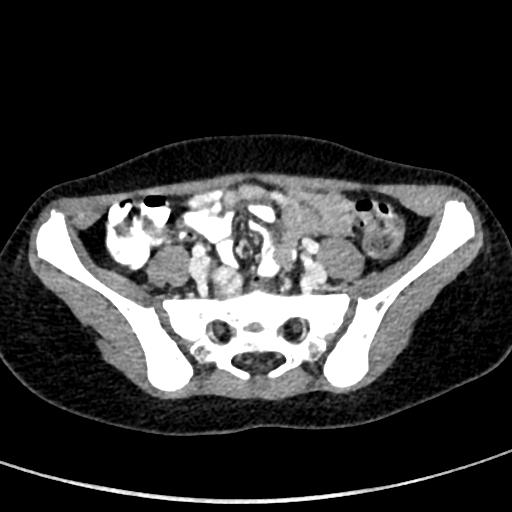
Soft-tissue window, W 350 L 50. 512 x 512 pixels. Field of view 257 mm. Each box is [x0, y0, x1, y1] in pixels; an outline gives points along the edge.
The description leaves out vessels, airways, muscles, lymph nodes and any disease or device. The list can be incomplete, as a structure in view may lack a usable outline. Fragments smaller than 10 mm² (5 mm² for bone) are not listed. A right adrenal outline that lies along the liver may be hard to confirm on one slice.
Pediatric CT, axial slice, 9-year-old female, contrast given.
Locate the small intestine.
Outline 244,183 279,191 341,192 353,202 352,224 357,234 352,237 305,235 297,243 296,260 286,263 275,276 264,276 257,269 262,235 248,227 250,212 241,208 233,215 231,227 234,233 232,251 244,282 237,295 219,297 214,294 211,280 213,270 222,262 216,248 201,235 191,241 175,239 172,224 186,209 182,204 185,196.
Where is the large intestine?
Outline 149,194 165,194 169,199 170,237 161,245 152,247 145,264 133,271 128,265 117,262 107,252 105,222 108,209 116,201; [249, 272, 273, 288]; outline 361,196 388,202 402,212 406,221 406,227 401,245 395,256 388,259 375,259 368,256 362,249 362,234 354,225 354,203.
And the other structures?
Skeleton: outline 52,210 63,215 72,247 80,263 91,275 130,301 144,308 153,308 160,326 191,366 192,374 186,384 173,391 153,385 148,379 143,348 118,308 102,293 38,255 37,235 51,217; outline 255,291 285,297 305,293 346,294 349,301 338,328 323,337 325,348 318,349 311,341 307,347 308,358 278,376 270,377 269,374 286,362 281,352 252,349 236,353 230,363 246,372 246,379 219,368 214,360 206,360 211,352 204,345 199,345 192,353 190,348 195,342 174,330 163,306 165,300 223,301 with a hole 292,316 306,318 310,323 307,337 298,345 276,335 278,326 with a hole 215,318 226,321 237,330 237,335 222,346 213,344 205,334 205,325; outline 449,201 464,204 473,221 473,235 398,293 384,312 372,338 368,349 368,368 364,375 349,386 333,385 324,374 324,365 353,321 358,299 373,297 400,279 422,259 436,236 445,205
Outer skin contour: outline 242,133 290,133 323,138 385,159 448,172 469,184 510,234 510,357 485,375 411,409 373,423 338,429 265,427 205,437 155,436 76,417 30,392 1,365 0,250 1,243 32,203 60,183 93,174 165,144 194,137